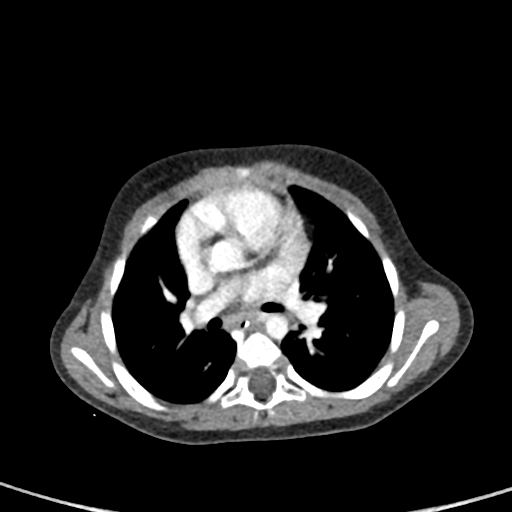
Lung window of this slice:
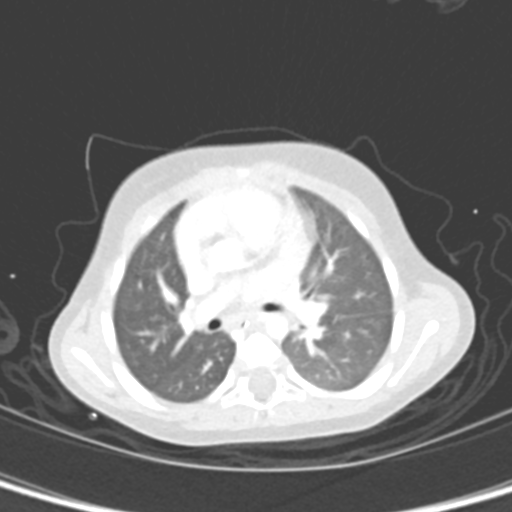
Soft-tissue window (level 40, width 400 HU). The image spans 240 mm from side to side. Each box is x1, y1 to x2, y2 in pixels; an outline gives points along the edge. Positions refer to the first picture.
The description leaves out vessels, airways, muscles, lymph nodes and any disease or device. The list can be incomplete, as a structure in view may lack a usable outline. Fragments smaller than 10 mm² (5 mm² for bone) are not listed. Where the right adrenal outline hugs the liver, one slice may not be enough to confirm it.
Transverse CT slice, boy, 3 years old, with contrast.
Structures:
| Structure | Location |
|---|---|
| Spinal canal | outline [259, 367, 264, 368, 271, 375, 275, 383, 275, 387, 272, 393, 266, 399, 260, 399, 256, 397, 253, 394, 249, 385, 254, 370] |
| Right lung | outline [180, 203, 184, 207, 173, 228, 173, 240, 188, 295, 177, 317, 184, 334, 178, 346, 195, 331, 206, 331, 208, 323, 215, 318, 221, 322, 220, 329, 235, 343, 235, 355, 223, 380, 207, 396, 189, 403, 168, 401, 157, 396, 130, 372, 118, 349, 112, 318, 114, 299, 131, 253, 162, 217] with a hole [160, 279, 178, 297, 177, 304, 165, 300, 161, 294] |
| Left lung | outline [294, 185, 314, 190, 333, 202, 370, 241, 381, 260, 394, 300, 393, 327, 384, 357, 364, 381, 344, 391, 327, 391, 311, 384, 296, 372, 280, 349, 285, 335, 300, 324, 309, 337, 317, 337, 320, 334, 318, 321, 325, 309, 322, 303, 304, 299, 300, 290, 299, 275, 309, 243, 302, 217, 290, 193] |
| Heart | outline [235, 183, 266, 186, 291, 200, 305, 231, 306, 256, 297, 275, 278, 293, 242, 306, 215, 308, 201, 303, 192, 294, 178, 249, 176, 229, 187, 208, 210, 193] |
| Esophagus | x1=237 y1=315 x2=261 y2=330 |
| Skeleton | outline [72, 348, 79, 348, 83, 350, 91, 358, 99, 370, 113, 384, 111, 386, 106, 385, 93, 370, 73, 354]; x1=101 y1=313 x2=114 y2=351; x1=110 y1=260 x2=124 y2=293; outline [115, 363, 121, 366, 162, 409, 149, 407, 135, 399, 119, 381, 113, 367]; x1=142 y1=217 x2=155 y2=231; outline [230, 370, 233, 371, 234, 375, 232, 384, 219, 397, 215, 400, 211, 400, 211, 396, 226, 379]; outline [290, 365, 303, 380, 325, 394, 313, 395, 307, 391, 303, 400, 282, 400, 270, 408, 265, 407, 261, 409, 243, 403, 234, 403, 226, 407, 222, 405, 222, 398, 236, 387, 238, 380, 241, 377, 247, 379, 248, 391, 252, 394, 253, 399, 262, 405, 266, 405, 273, 397, 277, 385, 276, 377, 280, 374, 284, 377, 288, 384, 294, 388, 302, 390, 303, 388, 288, 376, 287, 369]; outline [256, 333, 265, 336, 279, 350, 280, 354, 270, 365, 257, 365, 254, 367, 250, 367, 238, 355, 238, 350, 247, 339, 251, 335]; outline [388, 364, 391, 365, 391, 370, 388, 376, 383, 383, 371, 394, 362, 398, 347, 398, 340, 395, 354, 390]; outline [348, 213, 353, 215, 364, 225, 368, 234, 366, 236, 353, 223]; x1=383 y1=258 x2=398 y2=294; outline [431, 320, 434, 320, 438, 323, 438, 328, 425, 339, 411, 362, 397, 381, 391, 386, 388, 385, 390, 379, 406, 363, 417, 345, 425, 325]; x1=391 y1=311 x2=404 y2=350 |
| Outer skin contour | outline [261, 144, 308, 144, 328, 148, 353, 159, 378, 180, 416, 249, 454, 282, 467, 298, 472, 313, 472, 329, 465, 349, 437, 381, 390, 415, 360, 429, 326, 435, 183, 444, 146, 434, 88, 404, 57, 373, 50, 342, 59, 317, 94, 255, 117, 193, 136, 172, 166, 156, 200, 148] |